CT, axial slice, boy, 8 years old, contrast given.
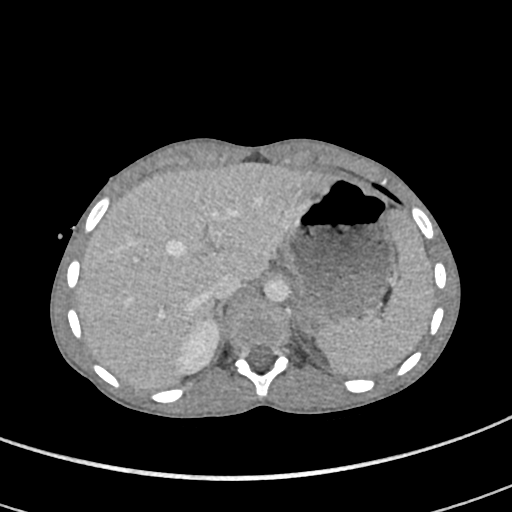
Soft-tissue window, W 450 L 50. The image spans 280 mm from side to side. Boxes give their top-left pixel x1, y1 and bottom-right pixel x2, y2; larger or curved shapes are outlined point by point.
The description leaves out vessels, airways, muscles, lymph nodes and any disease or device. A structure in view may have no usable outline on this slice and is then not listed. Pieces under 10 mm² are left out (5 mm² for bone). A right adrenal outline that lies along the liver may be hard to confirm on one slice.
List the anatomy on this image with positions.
[{"structure": "spinal canal", "location": ["outline [257, 344, 263, 344, 268, 346, 273, 353, 273, 363, 268, 369, 257, 370, 254, 369, 248, 363, 248, 351, 252, 346]"]},
{"structure": "liver", "location": ["outline [243, 162, 328, 173, 335, 177, 296, 205, 263, 275, 241, 285, 229, 299, 218, 299, 210, 315, 196, 320, 183, 332, 172, 359, 172, 368, 179, 377, 178, 384, 156, 392, 137, 389, 96, 359, 80, 322, 78, 283, 92, 234, 123, 193, 151, 176]"]},
{"structure": "spleen", "location": ["outline [392, 208, 408, 214, 421, 233, 433, 277, 433, 304, 429, 320, 415, 346, 396, 365, 371, 375, 342, 377, 332, 371, 326, 357, 314, 343, 314, 336, 328, 326, 355, 319, 379, 320, 383, 316, 401, 277, 399, 253, 386, 224, 386, 216]"]},
{"structure": "stomach", "location": ["outline [340, 177, 354, 180, 388, 201, 384, 224, 393, 246, 394, 264, 387, 285, 371, 310, 314, 328, 306, 320, 298, 289, 281, 264, 280, 253, 298, 206]"]},
{"structure": "right adrenal gland", "location": ["x1=213 y1=301 x2=225 y2=332"]},
{"structure": "right kidney", "location": ["outline [207, 317, 210, 317, 215, 324, 219, 336, 217, 346, 211, 358, 202, 369, 195, 373, 183, 375, 177, 372, 174, 368, 174, 360, 180, 342, 185, 333, 196, 322]"]},
{"structure": "skeleton", "location": ["x1=68 y1=262 x2=79 y2=286", "x1=68 y1=311 x2=79 y2=335", "outline [103, 199, 106, 199, 108, 202, 107, 208, 95, 226, 92, 229, 88, 230, 86, 228, 86, 221, 88, 216, 94, 206]", "x1=95 y1=366 x2=117 y2=385", "x1=154 y1=390 x2=181 y2=402", "outline [280, 357, 284, 357, 287, 362, 284, 368, 276, 374, 271, 380, 268, 385, 267, 391, 263, 395, 258, 394, 256, 391, 255, 384, 247, 376, 238, 370, 236, 364, 239, 360, 244, 360, 252, 372, 259, 376, 263, 376, 272, 369, 276, 361]", "x1=346 y1=380 x2=372 y2=391", "x1=399 y1=353 x2=419 y2=374", "outline [414, 209, 418, 209, 423, 212, 429, 220, 432, 229, 432, 235, 430, 237, 426, 236, 422, 232, 414, 219, 412, 214]", "x1=432 y1=309 x2=443 y2=332", "x1=434 y1=264 x2=445 y2=287"]},
{"structure": "outer skin contour", "location": ["outline [192, 138, 213, 138, 248, 146, 294, 138, 319, 140, 374, 160, 400, 178, 435, 219, 449, 245, 459, 275, 457, 318, 433, 364, 400, 391, 355, 409, 302, 415, 262, 406, 234, 415, 201, 419, 174, 419, 135, 411, 113, 401, 81, 375, 60, 352, 50, 321, 52, 286, 68, 239, 88, 205, 115, 174, 163, 146]"]}]